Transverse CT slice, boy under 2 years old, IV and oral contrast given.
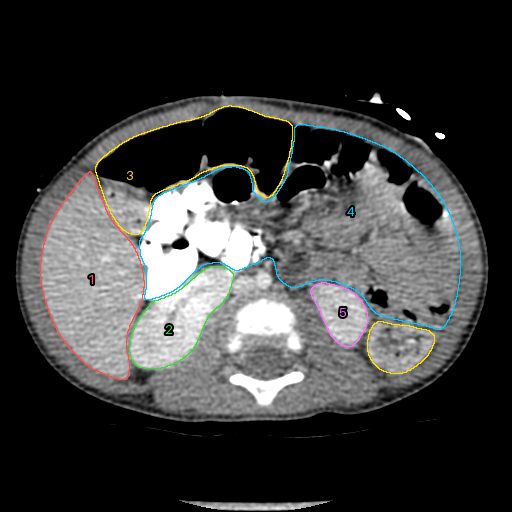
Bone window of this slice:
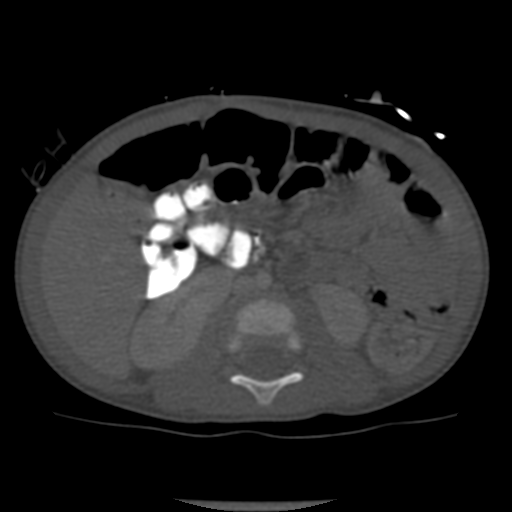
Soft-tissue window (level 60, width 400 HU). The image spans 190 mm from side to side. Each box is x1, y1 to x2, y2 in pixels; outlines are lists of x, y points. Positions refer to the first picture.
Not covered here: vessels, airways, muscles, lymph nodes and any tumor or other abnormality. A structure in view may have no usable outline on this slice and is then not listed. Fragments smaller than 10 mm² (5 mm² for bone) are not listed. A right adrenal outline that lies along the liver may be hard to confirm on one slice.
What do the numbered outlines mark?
1: liver
2: right kidney
3: large bowel
4: small bowel
5: left kidney
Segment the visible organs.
- Liver: outline [89, 171, 107, 213, 135, 248, 143, 272, 142, 299, 127, 332, 129, 375, 126, 379, 92, 369, 68, 347, 52, 321, 41, 286, 40, 260, 49, 225, 68, 194]
- Large bowel: outline [228, 105, 286, 120, 292, 125, 289, 157, 273, 194, 269, 197, 261, 195, 246, 167, 221, 165, 156, 193, 150, 201, 142, 231, 131, 234, 123, 230, 104, 199, 95, 172, 97, 162, 133, 136, 197, 118]; outline [377, 321, 429, 330, 434, 335, 431, 350, 420, 363, 406, 372, 390, 373, 379, 369, 372, 362, 367, 351, 369, 330]
- Right kidney: outline [210, 266, 229, 269, 233, 273, 233, 280, 226, 298, 207, 318, 193, 349, 179, 361, 165, 367, 137, 366, 130, 357, 129, 345, 139, 317, 154, 300, 174, 293]
- Small bowel: outline [297, 124, 336, 129, 382, 145, 411, 164, 438, 193, 453, 221, 460, 250, 457, 296, 451, 315, 441, 329, 379, 315, 357, 291, 335, 281, 320, 279, 290, 287, 278, 278, 274, 262, 269, 257, 239, 270, 219, 262, 207, 263, 173, 291, 152, 299, 144, 298, 146, 272, 139, 240, 148, 226, 154, 199, 214, 170, 236, 166, 249, 172, 255, 194, 264, 201, 269, 200, 287, 175]
- Left kidney: x1=310 y1=282 x2=367 y2=346
- Bone: outline [294, 371, 300, 371, 303, 374, 303, 378, 300, 381, 290, 383, 282, 387, 276, 393, 271, 401, 266, 405, 259, 404, 255, 396, 245, 387, 242, 385, 234, 384, 229, 380, 230, 376, 237, 373, 241, 373, 257, 380, 270, 381]; x1=250 y1=314 x2=280 y2=322
- Body surface (skin): outline [193, 98, 286, 100, 359, 112, 417, 138, 447, 165, 465, 190, 480, 221, 487, 249, 488, 273, 485, 298, 475, 328, 459, 356, 437, 379, 409, 397, 365, 413, 321, 415, 290, 421, 186, 423, 158, 419, 106, 403, 77, 388, 50, 365, 26, 327, 16, 291, 17, 245, 31, 203, 45, 183, 73, 155, 106, 130, 150, 108]